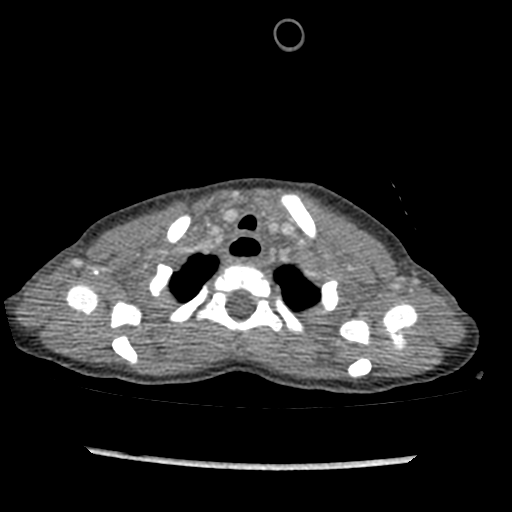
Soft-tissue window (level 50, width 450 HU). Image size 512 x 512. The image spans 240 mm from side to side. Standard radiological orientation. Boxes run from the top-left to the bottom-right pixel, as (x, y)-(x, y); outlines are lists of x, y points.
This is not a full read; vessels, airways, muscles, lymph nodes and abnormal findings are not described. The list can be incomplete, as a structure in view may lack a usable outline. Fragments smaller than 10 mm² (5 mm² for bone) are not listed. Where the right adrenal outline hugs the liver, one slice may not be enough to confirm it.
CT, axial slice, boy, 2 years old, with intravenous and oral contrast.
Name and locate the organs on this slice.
[{"structure": "right lung", "location": ["outline (196, 254) (201, 254) (203, 256) (214, 256) (217, 259) (217, 265) (211, 275) (203, 282) (198, 291) (190, 299) (183, 301) (173, 293) (170, 287) (170, 282) (174, 274) (176, 272) (179, 272) (188, 260)"]},
{"structure": "esophagus", "location": ["(219, 232)-(267, 264)"]},
{"structure": "spinal canal", "location": ["(226, 290)-(255, 318)"]},
{"structure": "left lung", "location": ["(275, 266)-(319, 309)"]},
{"structure": "bones", "location": ["(66, 286)-(97, 313)", "(111, 302)-(140, 327)", "(112, 336)-(137, 363)", "(149, 264)-(172, 296)", "(167, 217)-(189, 241)", "outline (204, 286) (207, 289) (205, 298) (187, 319) (183, 321) (173, 320) (171, 317) (173, 313) (180, 306) (189, 302) (198, 295)", "outline (217, 292) (224, 294) (225, 310) (227, 314) (238, 324) (247, 320) (256, 310) (260, 301) (265, 300) (272, 312) (279, 319) (282, 325) (281, 327) (278, 331) (276, 331) (269, 325) (256, 325) (244, 330) (238, 328) (229, 328) (218, 321) (214, 321) (206, 317) (199, 318) (198, 313) (206, 307) (211, 301) (213, 295)", "(215, 265)-(270, 297)", "(276, 299)-(300, 330)", "outline (285, 195) (297, 196) (311, 216) (315, 227) (315, 231) (312, 236) (307, 234) (291, 218) (292, 216) (282, 202) (282, 197)", "(322, 280)-(338, 310)", "(340, 320)-(369, 344)", "(348, 358)-(371, 376)", "outline (404, 304) (409, 305) (413, 308) (416, 314) (416, 319) (411, 325) (404, 326) (394, 333) (396, 335) (401, 334) (403, 338) (402, 340) (404, 342) (400, 348) (397, 348) (394, 343) (394, 340) (391, 337) (391, 333) (387, 330) (384, 324) (383, 319) (387, 312) (392, 308)"]},
{"structure": "skin surface", "location": ["outline (245, 177) (287, 179) (322, 186) (383, 224) (409, 254) (449, 291) (473, 321) (477, 343) (470, 358) (451, 373) (424, 383) (373, 394) (340, 394) (290, 387) (248, 373) (227, 373) (190, 383) (142, 385) (83, 375) (36, 357) (20, 346) (8, 318) (9, 300) (37, 270) (90, 226) (117, 210) (166, 192)"]}]